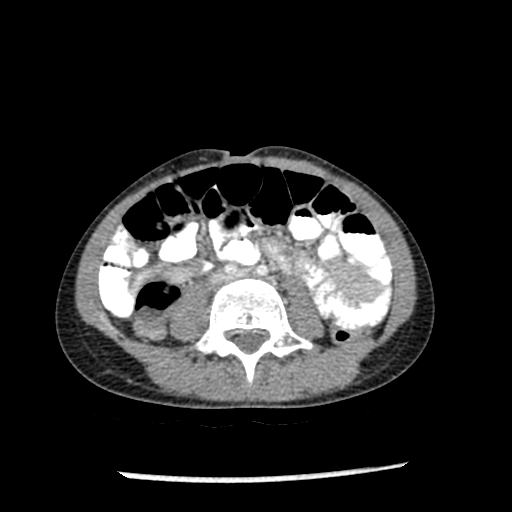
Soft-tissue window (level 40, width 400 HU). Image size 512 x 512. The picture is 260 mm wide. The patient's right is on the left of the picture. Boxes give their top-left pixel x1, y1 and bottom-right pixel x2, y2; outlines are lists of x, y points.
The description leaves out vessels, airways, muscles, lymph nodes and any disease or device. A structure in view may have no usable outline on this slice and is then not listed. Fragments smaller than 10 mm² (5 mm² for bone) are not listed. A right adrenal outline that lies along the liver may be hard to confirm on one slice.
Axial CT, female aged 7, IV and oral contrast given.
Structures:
[{"structure": "small bowel", "location": ["outline [237, 160, 256, 160, 318, 174, 340, 187, 363, 207, 379, 230, 392, 264, 391, 303, 383, 321, 361, 330, 330, 324, 320, 315, 309, 289, 293, 273, 266, 264, 240, 265, 232, 261, 223, 263, 204, 277, 187, 282, 181, 298, 161, 317, 123, 320, 102, 305, 98, 291, 98, 265, 119, 218, 127, 208, 144, 193, 172, 178]"], "area": "area 84.8 cm²"},
{"structure": "large bowel", "location": ["x1=132 y1=319 x2=167 y2=341", "x1=329 y1=327 x2=371 y2=344"], "area": "area 3.2 cm²"},
{"structure": "bone", "location": ["outline [241, 279, 261, 280, 272, 286, 282, 301, 291, 330, 311, 344, 310, 348, 299, 347, 281, 356, 270, 351, 262, 354, 255, 363, 251, 381, 247, 378, 242, 361, 235, 354, 221, 356, 215, 350, 202, 351, 197, 345, 210, 327, 210, 313, 216, 294, 222, 287] with a hole [237, 327, 265, 328, 270, 332, 270, 338, 256, 352, 245, 354, 222, 334, 224, 330]"]},
{"structure": "body surface (skin)", "location": ["outline [275, 146, 307, 152, 347, 172, 383, 198, 405, 223, 423, 255, 433, 290, 433, 324, 417, 359, 395, 379, 377, 389, 343, 401, 304, 408, 172, 407, 121, 396, 85, 378, 71, 364, 60, 345, 56, 330, 56, 300, 68, 260, 92, 221, 134, 182, 177, 156, 198, 150, 215, 150, 239, 158]"]}]